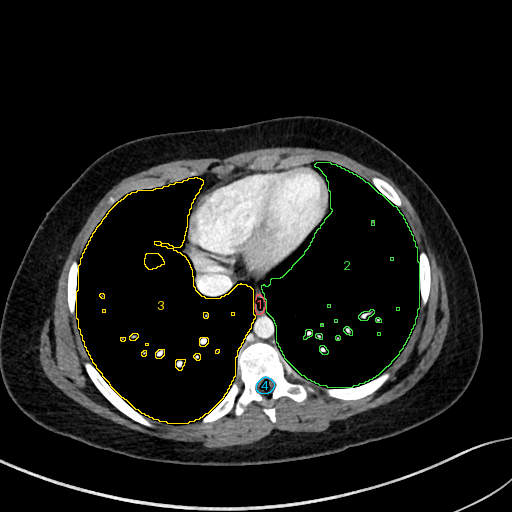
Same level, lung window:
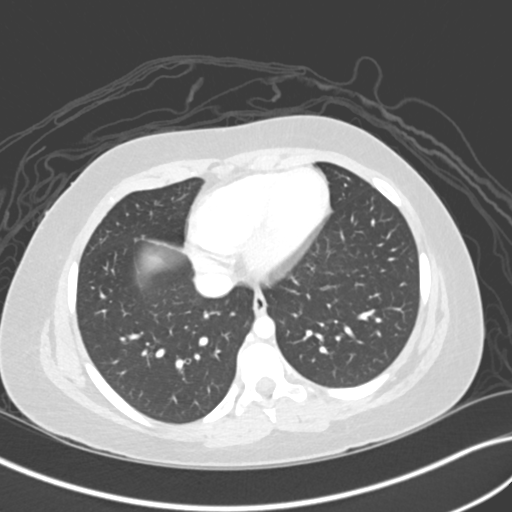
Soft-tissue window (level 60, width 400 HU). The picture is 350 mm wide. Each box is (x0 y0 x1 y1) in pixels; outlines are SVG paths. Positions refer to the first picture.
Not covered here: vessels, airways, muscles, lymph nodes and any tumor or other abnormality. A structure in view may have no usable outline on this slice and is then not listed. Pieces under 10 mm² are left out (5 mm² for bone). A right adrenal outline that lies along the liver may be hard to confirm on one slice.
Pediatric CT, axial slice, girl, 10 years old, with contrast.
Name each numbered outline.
1: esophagus
2: left lung
3: right lung
4: spinal canal
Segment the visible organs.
Spinal canal: outline M265 376L270 378L274 382V387L268 393H260L256 390V384L261 378Z
Right lung: outline M194 177L202 179L203 184L191 204L182 245L173 249L186 257L192 269L193 285L206 298H219L240 283L250 286L253 289L255 318L237 351L235 376L223 398L199 419L188 423H167L135 409L110 386L92 362L76 318L78 265L96 227L127 194L161 188Z with a hole M147 253H157L164 263L149 269L144 263Z with a hole M201 337L208 339L204 346L199 344Z with a hole M159 349H163L164 354L157 358L155 353Z with a hole M177 359L185 360L180 370L175 366Z
Left lung: outline M316 162L336 164L368 182L397 207L417 247L419 308L409 337L399 354L378 375L352 387L319 385L301 375L284 358L276 342V326L266 312V300L261 289V285L267 286L271 278H279L291 268L332 210L328 182L314 166Z with a hole M371 309L374 312L366 320L358 317Z with a hole M321 345L328 351L326 354L319 350Z
Heart: outline M301 167L314 169L323 178L328 193L325 212L309 232L278 262L259 275L244 277L224 271L197 272L187 248L191 215L197 203L210 192L246 176L286 172Z
Esophagus: (255 294 265 314)
Bones: outline M74 263L77 267L75 298L73 310H70L68 305L67 284L70 268Z; outline M87 364L94 368L108 386L127 405L141 416L148 423V425L136 421L118 409L99 390L93 382L87 371Z; outline M234 385L237 388V392L234 396L231 408L221 417L213 421H204V419L226 397Z; outline M257 343L267 344L277 352L284 379L289 384L301 386L305 391V397L301 401H296L286 395L274 398L273 392L276 383L273 379L264 375L256 382L254 388L261 396V399L259 401L253 399L246 404L240 403L239 406L242 411L240 414H237L236 409L245 389L242 371L239 366V357L245 349Z; (264 408 275 421); outline M384 375H387V377L375 390L370 394L358 399L345 400L335 397L331 395L329 392L330 390L334 389L356 388L376 380Z; outline M375 178L384 181L394 190L400 199V203L398 205L388 198L375 185Z; outline M422 254H424L427 258L430 270V288L427 299L425 301L422 297L420 286V256Z
Skin surface: outline M291 116L328 118L372 136L421 178L449 215L471 262L483 328L477 367L458 399L434 418L395 437L322 457L251 467H186L149 463L81 443L46 429L31 419L1 383V310L36 230L58 199L93 162L127 142L158 134L231 128Z